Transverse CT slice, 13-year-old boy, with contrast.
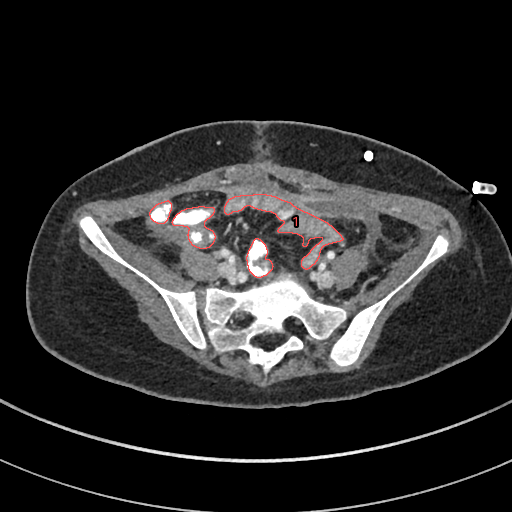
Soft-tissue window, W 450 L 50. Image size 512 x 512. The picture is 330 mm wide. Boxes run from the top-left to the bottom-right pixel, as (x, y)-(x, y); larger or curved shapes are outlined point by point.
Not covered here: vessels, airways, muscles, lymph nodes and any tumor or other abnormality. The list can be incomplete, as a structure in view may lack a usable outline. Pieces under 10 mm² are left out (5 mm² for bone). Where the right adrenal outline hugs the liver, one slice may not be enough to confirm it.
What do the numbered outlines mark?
1: small intestine
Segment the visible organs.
- Small intestine: outline (167, 200) (171, 203) (171, 210) (167, 220) (164, 223) (157, 223) (153, 221) (149, 215) (150, 210) (156, 204); outline (198, 206) (214, 208) (213, 214) (204, 222) (204, 225) (212, 230) (215, 235) (213, 243) (206, 248) (199, 248) (192, 245) (187, 235) (189, 229) (186, 226) (173, 225) (171, 222) (175, 215) (181, 210); outline (253, 194) (271, 195) (290, 202) (297, 208) (327, 222) (343, 239) (324, 245) (315, 263) (305, 269) (301, 266) (301, 260) (322, 239) (321, 237) (311, 238) (307, 245) (303, 246) (303, 238) (300, 235) (277, 231) (284, 222) (270, 211) (247, 205) (241, 210) (233, 211) (229, 214) (224, 212) (224, 206) (228, 199) (234, 196); outline (255, 238) (260, 239) (265, 244) (267, 249) (267, 254) (265, 258) (269, 259) (273, 266) (272, 269) (266, 275) (261, 277) (256, 277) (249, 271) (246, 260) (248, 250)
- Bones: outline (87, 216) (96, 223) (113, 250) (133, 268) (161, 288) (171, 292) (182, 293) (191, 291) (194, 293) (197, 322) (205, 341) (203, 348) (195, 346) (183, 334) (162, 295) (148, 281) (104, 253) (93, 243) (80, 225) (80, 221); outline (285, 279) (300, 286) (315, 302) (342, 309) (345, 318) (320, 339) (313, 337) (304, 322) (295, 315) (285, 317) (279, 330) (273, 328) (255, 333) (248, 343) (264, 352) (274, 351) (292, 336) (303, 344) (300, 349) (285, 352) (266, 371) (262, 364) (250, 361) (250, 354) (245, 349) (215, 350) (208, 333) (218, 324) (210, 321) (205, 312) (206, 291) (216, 288) (241, 293) with a hole (241, 304) (257, 319) (247, 328) (230, 330) (224, 323); outline (438, 236) (441, 236) (447, 241) (445, 252) (422, 268) (384, 304) (374, 320) (357, 358) (347, 365) (339, 365) (336, 363) (331, 357) (332, 349) (346, 332) (356, 315) (385, 298) (405, 282) (426, 259)
- Skin surface: outline (225, 120) (297, 121) (367, 136) (421, 158) (469, 191) (471, 199) (474, 202) (478, 200) (488, 210) (510, 244) (510, 326) (475, 355) (420, 381) (357, 399) (263, 410) (183, 403) (155, 397) (89, 375) (52, 355) (34, 335) (26, 308) (30, 255) (52, 205) (79, 178) (138, 146) (184, 128)